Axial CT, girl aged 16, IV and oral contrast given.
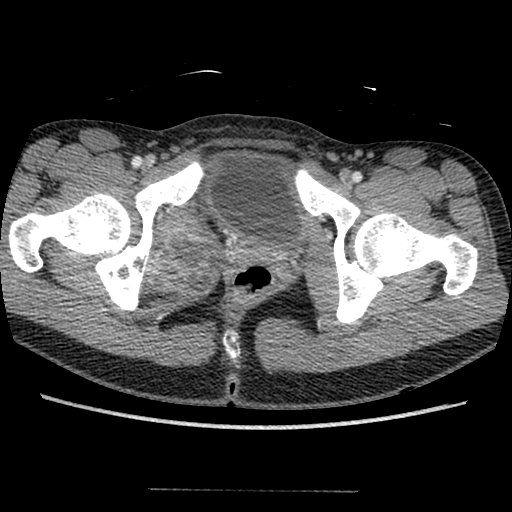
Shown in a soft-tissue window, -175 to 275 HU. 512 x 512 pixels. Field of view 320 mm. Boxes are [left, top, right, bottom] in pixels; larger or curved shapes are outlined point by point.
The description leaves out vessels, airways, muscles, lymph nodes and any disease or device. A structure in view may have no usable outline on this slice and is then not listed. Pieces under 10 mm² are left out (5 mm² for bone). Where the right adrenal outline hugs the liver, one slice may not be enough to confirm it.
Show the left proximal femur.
Outline 383,213 399,217 432,238 450,235 473,246 477,253 476,264 469,284 456,294 446,293 443,285 448,268 440,258 431,259 402,273 383,274 365,268 356,253 356,238 366,221.
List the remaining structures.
Urinary bladder: outline 234,151 281,158 287,163 304,219 305,235 300,244 282,247 251,241 235,234 214,217 205,194 208,169 219,154
Rectum: outline 253,263 260,263 269,267 274,273 275,283 268,290 252,299 237,314 231,315 228,309 230,282 234,274 241,267
Uterus and cervix: outline 239,242 245,242 269,248 274,252 275,255 270,259 262,261 238,261 234,258 232,254 232,249
Right proximal femur: outline 94,194 112,197 128,216 129,232 120,249 112,253 84,253 49,235 39,242 37,253 42,264 36,271 24,271 16,263 9,247 9,232 14,221 29,213 47,216 69,210
Other bones: [69, 250, 76, 254]; outline 193,162 196,162 202,171 197,187 180,205 164,202 158,206 151,226 152,241 147,266 149,269 145,271 140,283 137,304 132,310 121,309 111,300 95,266 102,259 138,244 143,224 135,203 136,195 150,184 181,171; outline 224,338 229,348 236,353 234,357 232,357 227,350 227,347 224,343; outline 300,170 305,170 323,186 336,191 359,210 358,216 345,233 344,255 348,263 357,260 365,269 379,273 383,287 355,322 341,322 336,315 339,301 339,286 333,256 337,237 336,223 328,213 312,215 304,207 295,182
Skin surface: outline 212,114 286,118 354,144 391,140 437,142 453,146 475,159 496,184 510,215 510,298 492,347 438,379 383,399 325,409 247,409 230,405 182,405 130,395 77,375 22,345 12,331 1,298 0,229 1,213 14,172 33,132 48,122 75,118 157,130